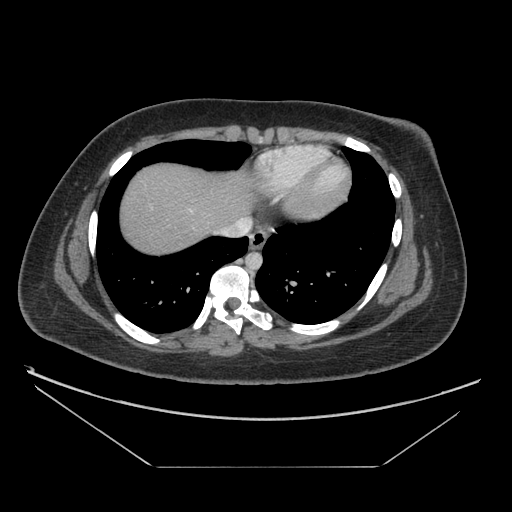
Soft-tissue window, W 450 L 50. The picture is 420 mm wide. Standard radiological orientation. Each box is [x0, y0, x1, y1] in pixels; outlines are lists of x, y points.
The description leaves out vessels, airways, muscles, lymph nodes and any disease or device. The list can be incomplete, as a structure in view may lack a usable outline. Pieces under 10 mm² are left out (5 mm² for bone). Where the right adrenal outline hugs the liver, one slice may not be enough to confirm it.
Axial CT image, 13 y, female, with intravenous and oral contrast.
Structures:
[{"structure": "right lung", "location": ["outline 178,140 244,142 251,151 238,167 229,169 206,169 177,161 156,161 139,168 127,182 117,208 117,225 122,239 136,252 157,258 176,254 213,237 245,237 247,250 212,273 201,310 191,323 180,329 156,333 126,317 114,304 102,282 96,256 98,213 110,181 133,156 158,144"]},
{"structure": "liver", "location": ["outline 157,163 207,173 248,171 255,188 255,206 247,215 221,225 177,251 157,255 139,251 127,242 122,233 120,204 135,174"]},
{"structure": "spinal canal", "location": ["[228, 297, 240, 308]"]},
{"structure": "esophagus", "location": ["[249, 230, 267, 249]"]},
{"structure": "heart", "location": ["outline 290,144 321,144 349,167 351,184 346,198 317,219 296,219 285,215 256,184 253,163 257,155 268,148"]},
{"structure": "left lung", "location": ["outline 344,148 368,154 387,179 395,203 389,245 367,288 350,307 320,323 296,323 274,310 256,288 256,275 264,261 262,250 279,228 317,222 348,201 352,167 with a hole 327,269 334,271 329,277 325,274 with a hole 287,278 298,284 294,288 290,286 286,292 283,287"]},
{"structure": "left breast", "location": ["outline 378,118 406,120 424,130 433,146 436,168 421,175 404,171 368,136 369,125"]},
{"structure": "bones", "location": ["[88, 212, 97, 253]", "outline 127,152 131,152 129,158 116,172 111,175 109,172 113,163 120,156", "outline 118,314 150,336 157,339 158,341 155,343 145,343 131,336 116,321 116,315", "outline 227,266 238,266 246,271 249,278 247,297 250,298 252,290 258,295 256,300 251,301 248,299 247,303 253,309 262,312 265,318 266,314 269,314 271,317 269,322 271,326 268,329 261,328 243,314 234,313 234,310 240,306 241,301 232,296 225,300 222,307 227,312 226,319 241,318 242,324 238,334 232,327 215,316 216,309 213,306 209,309 204,322 198,328 194,327 204,307 206,298 214,296 210,290 212,277 217,271", "outline 333,320 335,320 338,323 337,325 332,330 323,334 301,334 292,329 296,324 315,325 323,324", "outline 349,137 361,142 369,150 357,150 346,145 346,139", "outline 384,264 386,266 386,270 383,279 373,295 360,308 358,308 365,299 368,288 374,277", "[389, 174, 401, 196]", "[392, 220, 401, 245]"]},
{"structure": "skin surface", "location": ["outline 190,98 310,100 402,118 420,126 435,149 459,227 467,269 463,307 448,337 426,357 376,375 327,383 245,387 195,385 129,373 83,357 34,332 20,310 18,277 34,225 54,188 83,148 114,121 148,106"]}]